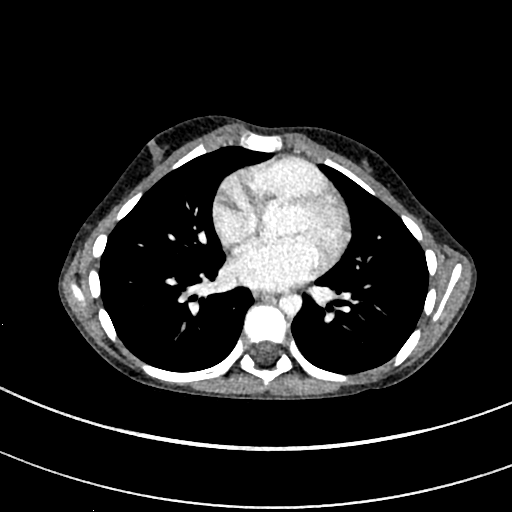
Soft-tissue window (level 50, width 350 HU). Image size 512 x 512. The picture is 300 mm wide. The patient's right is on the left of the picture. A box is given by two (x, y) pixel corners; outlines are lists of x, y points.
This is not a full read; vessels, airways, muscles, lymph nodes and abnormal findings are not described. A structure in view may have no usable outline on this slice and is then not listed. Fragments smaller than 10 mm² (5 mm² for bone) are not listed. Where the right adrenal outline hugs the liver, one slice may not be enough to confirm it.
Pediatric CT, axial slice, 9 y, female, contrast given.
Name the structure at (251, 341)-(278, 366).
Spinal canal.
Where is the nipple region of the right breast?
Outline (154, 138) (160, 146) (169, 144) (169, 148) (166, 154) (156, 166) (153, 165) (151, 153) (146, 145); about 1.3 cm² on this slice.
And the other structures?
Right lung: outline (228, 146) (267, 156) (231, 171) (219, 182) (211, 203) (211, 221) (225, 258) (213, 278) (200, 273) (199, 281) (180, 289) (176, 300) (179, 304) (186, 304) (193, 316) (200, 310) (200, 299) (212, 294) (245, 288) (253, 301) (243, 316) (235, 344) (219, 362) (193, 371) (156, 367) (135, 355) (116, 331) (102, 299) (102, 255) (108, 237) (118, 223) (157, 182) (191, 160) with a hole (202, 229) (208, 240) (205, 245) (197, 240) (196, 235) with a hole (172, 276) (178, 282) (175, 287) (164, 282); about 73.1 cm² on this slice
Left lung: outline (322, 165) (340, 172) (396, 214) (419, 244) (427, 266) (423, 307) (409, 336) (382, 364) (353, 373) (330, 371) (310, 362) (298, 347) (291, 328) (302, 308) (304, 296) (324, 309) (329, 308) (323, 316) (326, 323) (334, 319) (338, 310) (347, 313) (358, 302) (349, 291) (338, 293) (316, 282) (342, 258) (352, 238) (346, 201) (321, 169); about 52.3 cm² on this slice
Heart: outline (279, 153) (309, 160) (332, 183) (347, 208) (350, 239) (338, 260) (312, 281) (286, 291) (252, 289) (233, 282) (225, 273) (226, 254) (214, 225) (213, 202) (220, 184) (232, 172) (265, 162); about 50.5 cm² on this slice
Esophagus: (257, 291)-(279, 298)
Nipple region of the left breast: (359, 156)-(376, 173)
Skeleton: (72, 285)-(83, 299); (89, 271)-(99, 297); (93, 234)-(106, 256); (99, 309)-(115, 339); (117, 194)-(140, 219); outline (239, 341) (241, 341) (242, 345) (241, 353) (223, 373) (215, 377) (189, 382) (174, 382) (154, 377) (147, 373) (143, 368) (144, 366) (150, 366) (160, 370) (178, 373) (196, 372) (204, 370) (211, 368) (224, 360) (231, 353); outline (200, 145) (203, 147) (205, 152) (196, 155) (177, 167) (173, 166) (184, 156); outline (245, 355) (248, 355) (250, 357) (253, 362) (253, 367) (260, 371) (275, 370) (277, 368) (276, 365) (279, 359) (283, 355) (285, 355) (289, 359) (291, 367) (288, 370) (280, 373) (267, 383) (265, 383) (263, 379) (245, 370) (242, 367) (241, 361); (242, 134)-(281, 151); (245, 306)-(286, 342); outline (292, 341) (299, 353) (310, 364) (322, 370) (343, 376) (345, 377) (345, 379) (342, 381) (326, 380) (317, 378) (310, 374) (304, 369) (293, 355) (290, 349) (290, 344); outline (326, 160) (330, 160) (351, 172) (365, 183) (373, 191) (373, 193) (369, 192) (335, 167) (325, 163); outline (417, 330) (420, 334) (417, 343) (409, 354) (400, 363) (396, 365) (396, 357) (399, 351) (410, 336); (402, 216)-(422, 239); (424, 289)-(436, 314); (426, 250)-(436, 274); outline (457, 264) (461, 266) (460, 275) (454, 284) (441, 313) (435, 320) (433, 317) (438, 310) (442, 298) (450, 282) (453, 269)
Outer skin contour: outline (207, 115) (228, 116) (263, 126) (324, 128) (363, 144) (396, 172) (467, 252) (475, 267) (473, 293) (449, 336) (422, 366) (393, 385) (342, 399) (298, 403) (224, 401) (176, 395) (146, 387) (116, 369) (89, 344) (64, 308) (59, 291) (60, 273) (76, 234) (150, 140) (176, 124)